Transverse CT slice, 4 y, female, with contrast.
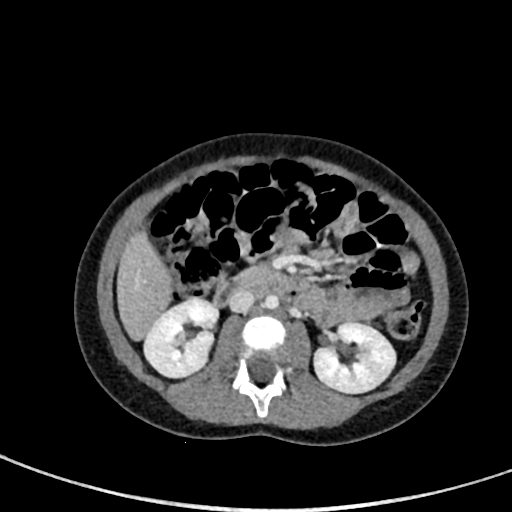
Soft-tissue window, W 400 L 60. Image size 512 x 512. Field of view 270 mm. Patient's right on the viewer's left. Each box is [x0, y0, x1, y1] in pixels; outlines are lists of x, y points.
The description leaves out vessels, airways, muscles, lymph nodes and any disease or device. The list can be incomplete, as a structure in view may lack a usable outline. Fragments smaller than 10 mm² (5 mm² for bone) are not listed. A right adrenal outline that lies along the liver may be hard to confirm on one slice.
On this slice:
Liver: outline 137,232 146,233 167,268 171,281 171,294 165,309 145,335 136,340 130,336 121,318 117,277 125,246 129,238. Right kidney at outline 192,298 206,300 218,311 218,318 213,326 212,348 207,363 200,370 186,377 169,378 160,374 148,362 143,352 144,341 151,328 167,310. Small intestine: outline 273,159 295,160 339,174 371,190 393,207 408,228 419,256 419,265 410,279 409,303 383,321 349,320 328,327 317,325 308,311 298,307 300,291 293,276 306,277 332,288 342,279 338,268 355,265 359,261 340,253 329,226 314,244 289,245 254,262 246,259 232,261 225,248 216,241 186,247 170,263 164,261 147,226 169,194 200,174. Large intestine: outline 212,242 220,245 229,257 231,265 227,278 212,299 192,296 175,300 173,298 173,278 170,272 172,264 186,249; outline 417,299 424,300 426,303 426,307 421,313 421,326 418,333 415,337 408,340 399,340 392,337 387,330 388,319 391,315 402,308 408,307. Duodenum at outline 232,277 238,278 240,280 240,289 229,297 227,305 223,307 217,307 214,305 213,301 225,282; outline 274,274 287,276 294,281 298,289 298,296 294,302 285,303 281,296 275,292 271,292 260,299 245,288 246,285 249,283 261,282. The pancreas is at outline 256,266 265,266 272,272 258,281 243,282 238,274 244,270. The spinal canal is at outline 259,357 268,358 272,362 274,368 273,376 270,379 262,382 254,379 249,371 249,366 251,362. The left kidney is at outline 350,322 374,328 390,343 395,352 393,368 383,382 373,389 355,394 342,393 324,384 317,376 314,366 315,352 324,347 335,348 342,365 354,363 359,350 358,344 353,340 346,344 338,334 338,327. Bones at outline 242,359 245,363 249,378 248,381 260,390 264,389 273,383 274,378 279,370 282,373 284,388 281,390 280,395 273,396 270,399 267,406 267,413 262,417 258,415 257,409 251,398 247,394 241,393 238,388 235,388 233,386 240,368 240,361; outline 262,316 273,318 281,324 284,329 283,341 281,343 277,343 274,347 271,347 269,349 250,348 243,337 244,328 250,320. Skin surface at outline 242,132 311,135 357,148 388,166 418,192 451,235 467,283 468,313 463,344 449,377 438,393 420,411 396,427 340,445 303,445 262,436 232,439 179,437 144,422 120,406 101,387 86,364 74,323 74,286 84,247 106,208 135,179 174,154 212,138.